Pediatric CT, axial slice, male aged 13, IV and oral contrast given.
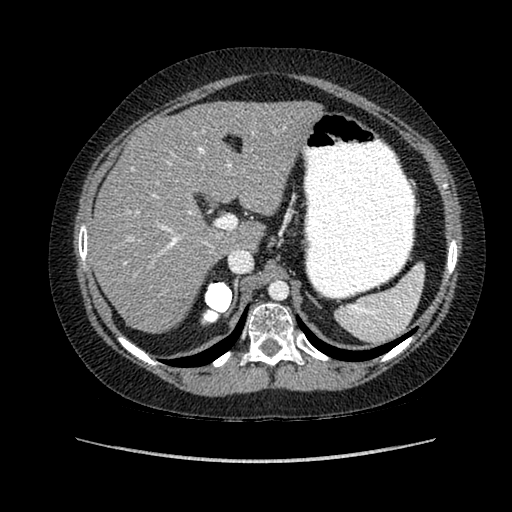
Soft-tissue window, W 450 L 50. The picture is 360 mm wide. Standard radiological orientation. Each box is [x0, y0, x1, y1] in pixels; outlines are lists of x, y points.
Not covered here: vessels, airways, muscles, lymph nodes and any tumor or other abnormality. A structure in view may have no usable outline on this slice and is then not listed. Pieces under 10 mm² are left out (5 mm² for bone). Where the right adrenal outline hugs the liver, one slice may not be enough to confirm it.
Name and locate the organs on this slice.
| Structure | Location |
|---|---|
| Liver | outline 224,101 311,101 321,104 322,108 303,131 275,213 265,215 247,209 237,199 216,201 199,191 193,192 197,209 212,226 227,230 244,222 260,223 266,228 264,237 255,252 237,248 219,258 210,267 191,306 179,322 163,331 144,331 122,317 94,273 89,236 98,195 125,146 140,128 197,104 |
| Right lung | outline 241,320 243,321 243,326 241,332 234,343 225,352 216,357 212,361 204,365 195,365 192,367 180,367 177,365 171,365 169,363 171,360 193,356 211,348 215,344 229,336 234,331 237,324 |
| Large intestine | [202, 274, 232, 322] |
| Spinal canal | [259, 339, 282, 356] |
| Left lung | outline 301,324 305,325 311,333 321,341 330,346 339,348 341,350 350,350 353,352 358,352 363,350 372,350 374,348 383,346 391,342 396,343 389,350 370,359 364,359 361,361 346,361 344,359 337,359 335,357 327,355 315,347 309,341 306,334 301,329 |
| Stomach | outline 330,111 347,114 377,133 397,154 415,192 414,240 406,263 387,282 348,298 330,298 318,293 305,269 303,142 314,119 |
| Spleen | outline 418,261 422,261 425,265 421,293 411,319 398,335 384,341 369,342 352,335 336,321 334,317 336,308 362,296 391,288 |
| Skeleton | [78, 226, 87, 258]; outline 120,338 125,339 141,350 155,363 148,363 134,355 124,347 119,340; [214, 353, 229, 366]; outline 263,304 277,304 288,309 287,311 291,318 293,343 301,357 300,360 302,363 294,359 280,359 274,364 247,359 241,364 244,355 250,351 252,340 249,333 249,319 254,310 with a hole 270,337 276,339 282,347 271,357 265,355 258,347 260,343; outline 299,334 302,334 315,349 326,357 326,359 317,359 299,347 296,343 296,339; outline 408,338 411,338 411,340 399,353 389,359 383,361 382,360 387,353; [447, 241, 457, 271] |
| Outer skin contour | outline 241,46 323,50 371,66 398,84 422,107 455,148 471,176 485,232 485,269 479,299 465,334 446,363 421,386 399,399 372,409 324,419 216,421 183,417 139,405 108,388 84,364 64,331 50,289 48,246 54,207 72,162 112,111 146,79 192,56 |